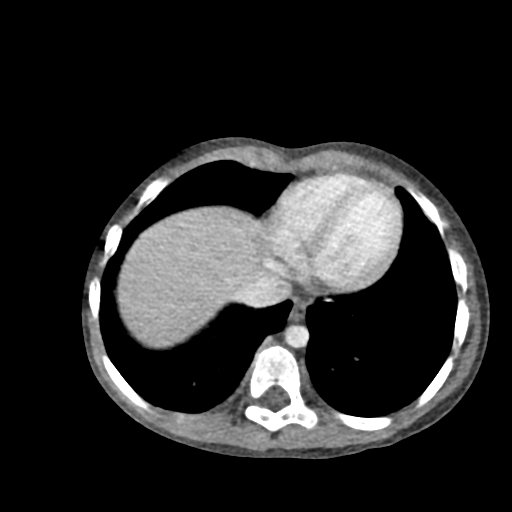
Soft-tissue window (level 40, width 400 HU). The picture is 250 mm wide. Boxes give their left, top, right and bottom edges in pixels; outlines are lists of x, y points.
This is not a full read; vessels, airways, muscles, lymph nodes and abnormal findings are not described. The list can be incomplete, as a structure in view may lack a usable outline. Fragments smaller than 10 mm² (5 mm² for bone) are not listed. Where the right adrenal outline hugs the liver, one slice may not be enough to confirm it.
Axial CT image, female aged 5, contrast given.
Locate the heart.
Outline (326, 173) (362, 176) (384, 187) (399, 206) (401, 230) (393, 258) (374, 282) (348, 292) (316, 294) (296, 287) (270, 269) (263, 253) (262, 236) (270, 210) (290, 185).
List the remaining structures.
Spinal canal: left=265, top=389, right=287, bottom=409
Right lung: outline (212, 162) (234, 162) (256, 172) (286, 174) (289, 179) (275, 199) (258, 212) (233, 203) (202, 203) (171, 211) (141, 229) (123, 252) (113, 276) (108, 300) (113, 327) (140, 350) (183, 356) (197, 353) (216, 341) (241, 315) (263, 312) (283, 302) (289, 302) (291, 307) (283, 326) (263, 337) (229, 393) (202, 411) (181, 411) (157, 405) (143, 397) (112, 362) (100, 326) (102, 281) (125, 230) (141, 212) (180, 177)
Left lung: outline (398, 189) (410, 196) (433, 227) (447, 257) (455, 288) (453, 334) (443, 362) (416, 397) (386, 413) (353, 415) (331, 405) (314, 385) (306, 361) (310, 341) (306, 316) (308, 309) (317, 302) (335, 304) (371, 288) (392, 267) (400, 253) (406, 228) (406, 215)
Esophagus: left=290, top=301, right=305, bottom=321
Liver: outline (210, 207) (227, 208) (261, 220) (262, 260) (276, 278) (292, 288) (291, 293) (269, 305) (228, 301) (184, 339) (165, 347) (148, 346) (130, 331) (120, 310) (118, 286) (124, 262) (140, 236) (155, 224) (185, 211)
Bones: left=89, top=281, right=99, bottom=317; outline (104, 356) (109, 360) (131, 389) (146, 405) (145, 407) (142, 407) (134, 403) (115, 384) (105, 368) (103, 361); left=105, top=226, right=121, bottom=252; left=140, top=181, right=166, bottom=203; outline (275, 346) (279, 346) (290, 353) (295, 361) (299, 376) (299, 395) (303, 405) (312, 411) (316, 417) (316, 421) (311, 427) (291, 422) (270, 430) (246, 415) (245, 412) (250, 406) (265, 408) (275, 413) (291, 403) (287, 391) (276, 382) (257, 397) (251, 394) (251, 379) (258, 355); left=339, top=414, right=389, bottom=430; outline (412, 192) (418, 197) (424, 197) (434, 206) (437, 211) (439, 219) (442, 222) (441, 231) (437, 224) (427, 214) (415, 198); outline (450, 358) (452, 364) (451, 368) (443, 383) (427, 401) (420, 404) (420, 399) (422, 395) (447, 360); left=450, top=251, right=466, bottom=289; left=455, top=300, right=469, bottom=343
Skin surface: outline (232, 137) (254, 138) (285, 146) (325, 142) (357, 142) (375, 146) (415, 167) (454, 207) (481, 261) (488, 292) (489, 328) (483, 358) (473, 381) (460, 400) (439, 420) (395, 443) (344, 456) (318, 459) (239, 457) (185, 445) (150, 430) (127, 414) (100, 384) (86, 350) (82, 298) (88, 266) (105, 226) (132, 191) (167, 159) (195, 144)